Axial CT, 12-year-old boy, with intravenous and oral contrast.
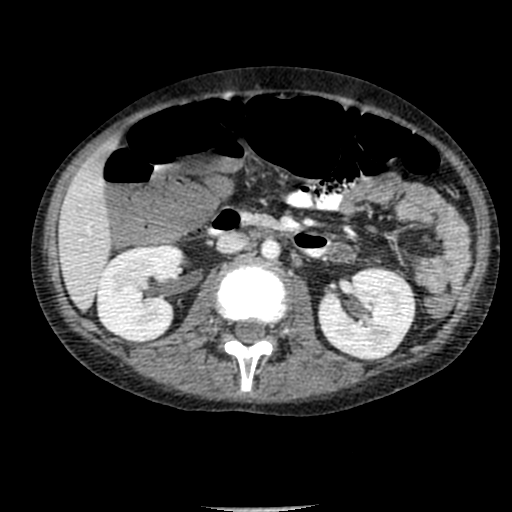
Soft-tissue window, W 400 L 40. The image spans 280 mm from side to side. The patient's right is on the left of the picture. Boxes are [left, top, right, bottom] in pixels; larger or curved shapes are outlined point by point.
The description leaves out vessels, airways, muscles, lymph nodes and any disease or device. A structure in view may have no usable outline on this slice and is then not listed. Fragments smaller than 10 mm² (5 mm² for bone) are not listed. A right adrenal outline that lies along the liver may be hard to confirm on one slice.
Anatomy:
Liver: outline 115,133 119,134 118,141 102,167 110,253 97,281 92,302 82,312 73,303 62,277 57,247 58,220 72,178 90,155
Duodenum: [209, 207, 241, 236]; [292, 231, 328, 257]
Small intestine: outline 389,173 398,174 407,182 432,187 465,221 474,269 461,291 444,289 428,293 418,285 410,257 431,257 435,253 434,242 425,229 405,227 386,213 353,218 340,213 297,208 286,200 298,185 313,182 337,185 361,176
Large intestine: outline 254,92 318,94 389,117 431,141 447,165 447,174 443,178 412,174 401,164 389,161 339,179 310,179 290,173 250,152 241,159 234,172 232,189 203,224 170,242 115,248 107,205 105,165 125,140 128,128 145,116 175,104 217,95; [425, 292, 454, 320]
Right kidney: outline 148,245 176,246 182,251 185,261 179,274 163,289 173,311 168,328 157,337 136,341 113,333 100,322 97,294 106,268 118,255
Left kidney: outline 368,268 383,268 399,275 409,284 415,299 413,319 406,334 390,354 381,358 357,357 332,345 323,335 318,318 324,295 355,272
Bones: outline 247,266 261,267 276,276 281,283 283,295 280,302 284,307 280,314 274,317 274,320 264,321 252,316 244,319 232,319 225,316 225,308 218,298 222,280 229,272; outline 264,340 272,345 272,350 270,353 263,353 258,357 251,380 251,386 249,390 244,391 241,388 242,377 238,359 233,354 228,353 225,350 224,345 226,342 229,341 237,341 248,350 254,344
Skin surface: outline 250,66 315,68 380,86 408,101 437,123 478,171 497,217 497,280 489,309 478,331 463,351 441,370 385,397 322,415 192,411 150,401 105,381 81,364 50,327 35,293 30,248 40,200 62,161 101,124 146,94 197,74